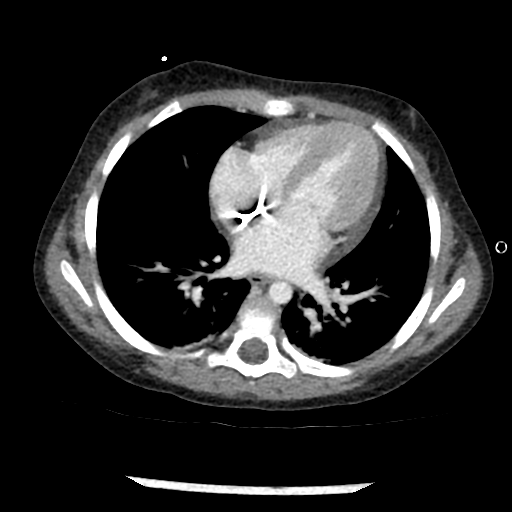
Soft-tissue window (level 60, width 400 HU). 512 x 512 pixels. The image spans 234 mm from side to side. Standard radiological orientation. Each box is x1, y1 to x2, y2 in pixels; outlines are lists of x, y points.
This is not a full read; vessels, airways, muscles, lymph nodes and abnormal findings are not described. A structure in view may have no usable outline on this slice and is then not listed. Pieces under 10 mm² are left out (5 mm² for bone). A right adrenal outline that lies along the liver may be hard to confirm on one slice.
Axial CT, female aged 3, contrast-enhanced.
Outlined structures:
[{"structure": "right lung", "location": ["outline [201, 106, 216, 106, 256, 116, 262, 123, 241, 134, 220, 153, 207, 180, 209, 221, 225, 241, 227, 256, 223, 258, 216, 253, 208, 260, 203, 259, 192, 238, 199, 265, 196, 269, 183, 264, 171, 267, 151, 257, 150, 267, 127, 261, 124, 264, 144, 274, 168, 276, 181, 299, 187, 303, 178, 318, 187, 318, 191, 308, 195, 314, 209, 297, 212, 316, 205, 319, 209, 328, 207, 332, 197, 339, 183, 342, 176, 340, 176, 334, 172, 332, 171, 340, 164, 345, 150, 340, 134, 328, 108, 294, 98, 262, 98, 210, 108, 177, 123, 154, 155, 126] with a hole [182, 151, 190, 164, 188, 176, 183, 170]", "outline [239, 280, 243, 280, 248, 284, 247, 292, 243, 296, 231, 320, 226, 326, 222, 327, 218, 323, 218, 310, 214, 302, 214, 292, 210, 288, 213, 287, 215, 289, 215, 284, 222, 281, 236, 282]"]},
{"structure": "right nipple area", "location": ["x1=137 y1=84 x2=159 y2=106"]},
{"structure": "heart", "location": ["outline [287, 117, 329, 117, 356, 122, 377, 137, 383, 147, 386, 164, 383, 194, 365, 234, 313, 281, 304, 285, 262, 272, 236, 273, 232, 267, 231, 246, 216, 227, 208, 201, 212, 173, 226, 150, 249, 132]"]},
{"structure": "esophagus", "location": ["x1=250 y1=274 x2=270 y2=287"]},
{"structure": "left lung", "location": ["x1=282 y1=304 x2=306 y2=337", "x1=301 y1=338 x2=317 y2=352", "outline [390, 150, 409, 171, 425, 207, 429, 229, 425, 279, 417, 302, 387, 340, 356, 359, 335, 363, 332, 355, 328, 357, 318, 353, 323, 348, 318, 335, 330, 326, 347, 331, 354, 322, 349, 315, 351, 308, 363, 310, 366, 303, 378, 302, 379, 296, 390, 301, 394, 297, 383, 290, 388, 284, 379, 283, 377, 276, 370, 287, 351, 293, 352, 279, 348, 275, 332, 277, 329, 273, 367, 236, 382, 209, 390, 180]"]},
{"structure": "left nipple area", "location": ["x1=401 y1=105 x2=416 y2=128"]},
{"structure": "bone", "location": ["outline [62, 261, 65, 261, 69, 264, 74, 271, 91, 301, 92, 304, 90, 306, 84, 301, 74, 287, 64, 277, 61, 268]", "x1=85 y1=194 x2=97 y2=250", "outline [96, 285, 100, 288, 115, 310, 127, 324, 161, 354, 155, 354, 139, 349, 125, 340, 119, 334, 111, 324, 100, 306, 96, 293]", "x1=103 y1=134 x2=129 y2=174", "x1=149 y1=101 x2=180 y2=125", "outline [256, 309, 272, 318, 269, 333, 273, 336, 275, 346, 280, 355, 295, 365, 295, 372, 292, 376, 287, 377, 279, 372, 268, 372, 254, 377, 244, 375, 230, 366, 221, 364, 209, 365, 208, 357, 210, 355, 223, 355, 227, 351, 234, 340, 234, 335, 242, 328, 243, 315, 248, 310] with a hole [253, 336, 259, 337, 268, 347, 268, 358, 261, 364, 247, 364, 236, 353, 241, 343]", "x1=265 y1=100 x2=291 y2=114", "outline [284, 338, 286, 338, 289, 344, 302, 355, 321, 362, 323, 364, 346, 368, 350, 372, 346, 375, 333, 377, 318, 376, 304, 372, 300, 369, 297, 362, 282, 345, 282, 341]", "outline [376, 123, 385, 128, 399, 142, 411, 161, 413, 166, 412, 169, 373, 128, 373, 126]", "outline [430, 288, 431, 299, 422, 320, 413, 333, 403, 343, 393, 348, 392, 346, 395, 343, 397, 334]", "x1=427 y1=196 x2=440 y2=258", "outline [460, 278, 464, 280, 464, 287, 462, 292, 440, 313, 434, 321, 430, 322, 429, 319, 435, 309]"]},
{"structure": "body surface (skin)", "location": ["outline [195, 61, 278, 78, 370, 88, 402, 100, 426, 120, 447, 155, 485, 238, 492, 262, 492, 286, 487, 304, 476, 323, 455, 345, 409, 380, 378, 397, 311, 410, 266, 411, 203, 405, 130, 383, 94, 360, 62, 329, 36, 288, 34, 256, 46, 216, 80, 146, 98, 115, 128, 88, 156, 72]"]}]